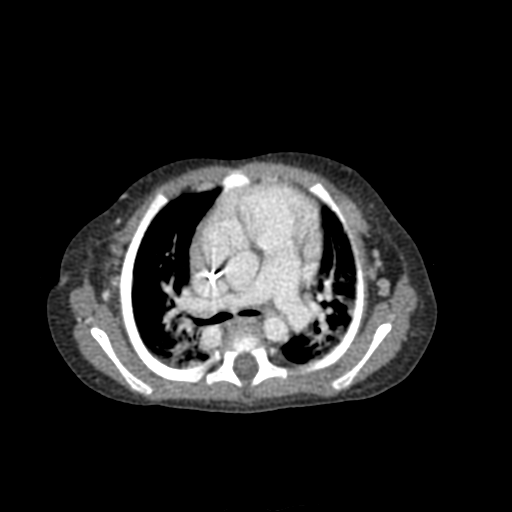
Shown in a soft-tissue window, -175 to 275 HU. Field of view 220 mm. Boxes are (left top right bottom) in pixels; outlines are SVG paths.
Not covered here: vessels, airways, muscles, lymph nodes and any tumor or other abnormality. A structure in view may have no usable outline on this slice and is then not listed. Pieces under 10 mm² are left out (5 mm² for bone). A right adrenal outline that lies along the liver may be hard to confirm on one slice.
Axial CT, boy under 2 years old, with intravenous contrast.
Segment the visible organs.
| Organ or tissue | Where |
|---|---|
| Right lung | outline M216 189L218 191L212 204L191 238L186 283L179 290L171 283L161 285L169 307L161 319L169 335V345L163 353H157L144 342L134 314V265L140 244L153 219L170 201L185 193Z |
| Heart | outline M274 181L296 187L318 205L321 231L319 260L313 282L298 287L303 309L295 315L284 314L270 297L257 304L221 308L210 315H199L183 307L179 302L182 290L190 285L193 275L208 268L206 247L198 229L218 198L238 188Z |
| Thymus | (190 235 207 272) |
| Spinal canal | (234 354 257 379) |
| Esophagus | (235 317 251 324) |
| Left lung | outline M299 334H304L310 338L311 341L316 345V349L318 352L311 359L303 363H296L290 361L285 357L282 352L283 346L293 336Z; outline M325 213H331L337 218L350 245L355 268V282L353 291L349 296L334 295L332 292V280L320 272V261L323 251L322 217Z; (327 298 348 329) |
| Bones | outline M94 327L102 330L106 334L113 352L120 363L134 377L151 389L149 393L135 389L131 386L111 358L91 334V329Z; outline M160 194L166 201L149 220L133 258L130 284L131 312L135 328L146 350L152 357L168 367L180 370L193 368L198 363L207 361L215 351L219 352L220 357L196 381L168 379L150 369L138 355L130 339L122 312L120 279L126 254L141 221Z; outline M244 337L254 338V347H262L265 351L267 360L273 366L284 369L286 371L285 377L273 376L254 384L253 379L258 372L259 365L256 357L251 351L244 349L234 357L232 364V370L239 380L240 385L225 380L208 383L206 377L220 368L224 362V354L227 351H233L235 349L233 345L236 338L240 340Z; (224 172 248 191); (269 348 275 354); outline M358 265L361 271V278L363 283V305L359 324L353 339L346 350L334 362L320 368L309 369L315 363L322 360L330 354L341 343L353 321V314L356 307V301L358 298Z; outline M316 184H320L326 191L331 200L338 208L344 219V222L329 203L310 189Z; outline M384 323H389L391 325L390 330L353 376L351 379V383L346 387H334L333 383L349 372L363 358L369 349L376 330L380 325Z |
| Skin surface | outline M274 152L314 154L348 166L371 185L414 242L431 283L436 317L430 340L412 370L392 387L366 398L251 413L127 403L107 397L84 383L60 354L47 316L51 289L64 254L77 233L134 182L161 166L192 158H241Z |